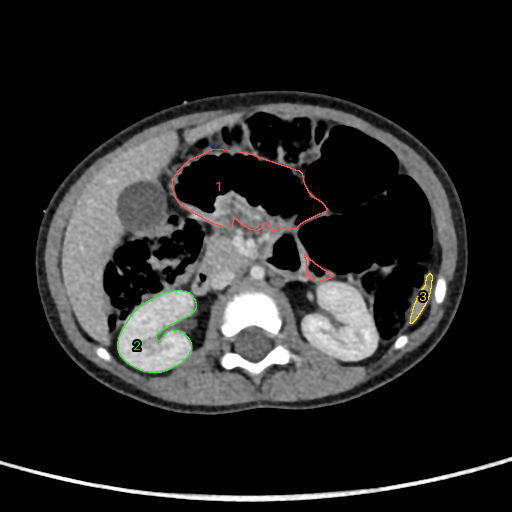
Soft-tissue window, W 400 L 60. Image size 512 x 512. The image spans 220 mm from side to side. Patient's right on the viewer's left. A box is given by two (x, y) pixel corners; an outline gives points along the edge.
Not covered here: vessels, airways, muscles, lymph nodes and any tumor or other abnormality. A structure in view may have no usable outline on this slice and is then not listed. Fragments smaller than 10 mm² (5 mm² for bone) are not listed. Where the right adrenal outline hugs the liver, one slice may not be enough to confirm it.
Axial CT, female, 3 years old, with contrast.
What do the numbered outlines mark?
1: small intestine
2: right kidney
3: spleen
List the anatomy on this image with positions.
Liver: outline (166, 132) (175, 133) (177, 144) (160, 171) (154, 177) (142, 175) (125, 181) (113, 199) (113, 212) (121, 232) (100, 275) (108, 335) (107, 343) (103, 343) (84, 329) (68, 297) (62, 266) (68, 224) (84, 190) (109, 162) (129, 148); outline (236, 113) (242, 113) (234, 119) (203, 133) (191, 142) (188, 142) (185, 139) (184, 134) (188, 130) (210, 120). Large intestine at outline (172, 210) (196, 218) (205, 230) (205, 242) (197, 264) (183, 284) (143, 301) (111, 335) (102, 286) (104, 266) (126, 230) (139, 234) (156, 232); (193, 137)-(211, 149); outline (259, 109) (288, 116) (321, 118) (330, 128) (348, 125) (375, 137) (396, 153) (400, 169) (410, 175) (427, 196) (434, 238) (423, 262) (428, 269) (403, 329) (391, 341) (384, 343) (380, 339) (369, 301) (357, 278) (327, 270) (312, 259) (301, 244) (299, 227) (328, 211) (327, 205) (306, 184) (306, 170) (262, 157) (246, 147) (228, 149) (219, 143) (217, 130) (220, 127). The gallbladder is at outline (136, 178) (154, 180) (160, 186) (163, 193) (163, 219) (159, 227) (150, 232) (138, 232) (130, 229) (123, 225) (116, 215) (115, 200) (118, 191) (127, 182). Right kidney: outline (173, 290) (189, 292) (195, 299) (196, 308) (190, 315) (163, 329) (156, 338) (159, 340) (167, 331) (179, 330) (189, 338) (191, 350) (181, 363) (167, 370) (140, 370) (120, 356) (117, 349) (120, 332) (139, 306) (155, 296). The small intestine is at outline (211, 149) (247, 152) (299, 170) (308, 191) (325, 205) (326, 211) (295, 229) (283, 227) (275, 231) (265, 222) (260, 229) (254, 230) (235, 218) (231, 227) (202, 218) (177, 201) (172, 190) (172, 178) (189, 159); (304, 254)-(332, 281). The duodenum is at (191, 264)-(210, 295); outline (283, 229) (290, 229) (297, 235) (304, 260) (304, 269) (301, 273) (294, 275) (283, 275) (272, 270) (264, 261) (264, 255) (273, 235). Pancreas: outline (214, 236) (228, 237) (232, 241) (234, 247) (248, 258) (248, 263) (241, 269) (214, 266) (209, 263) (206, 263) (204, 261) (204, 253) (210, 239). The spinal canal is at outline (250, 331) (260, 332) (265, 335) (269, 340) (268, 352) (262, 359) (258, 361) (248, 360) (240, 355) (236, 350) (236, 341) (238, 337) (241, 334). Left kidney at outline (332, 281) (353, 287) (363, 299) (377, 336) (375, 349) (364, 358) (338, 359) (310, 343) (302, 332) (302, 319) (310, 314) (324, 316) (335, 329) (345, 324) (317, 301) (318, 286). Spleen: (409, 273)-(432, 323). The bones are at (96, 348)-(110, 361); outline (246, 293) (261, 293) (272, 300) (281, 322) (277, 333) (272, 333) (254, 324) (242, 328) (231, 336) (224, 334) (222, 326) (226, 321) (225, 313) (228, 304) (232, 302) (236, 296); outline (278, 346) (281, 346) (288, 352) (289, 358) (287, 362) (283, 364) (272, 363) (266, 366) (258, 373) (251, 372) (244, 367) (238, 365) (232, 368) (226, 368) (222, 363) (223, 358) (226, 354) (233, 353) (239, 355) (243, 359) (253, 364) (256, 364) (263, 360) (270, 352); (397, 338)-(405, 345); (435, 279)-(445, 302). Skin surface at outline (260, 90) (315, 92) (352, 102) (409, 132) (439, 161) (459, 197) (467, 233) (467, 272) (459, 306) (439, 342) (422, 360) (392, 381) (342, 403) (313, 409) (249, 409) (219, 415) (178, 413) (147, 405) (89, 375) (63, 349) (50, 328) (37, 283) (37, 240) (44, 213) (58, 187) (77, 164) (131, 124) (189, 100).